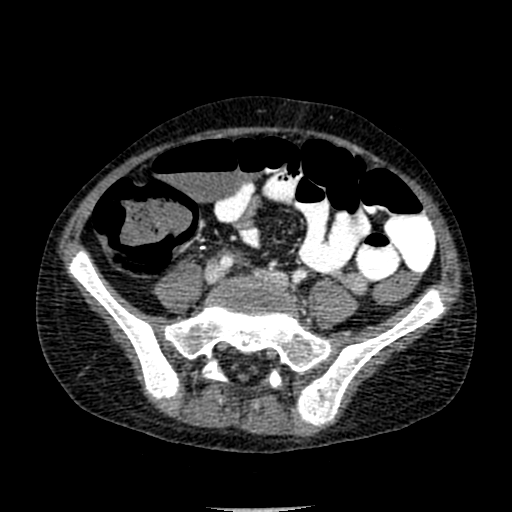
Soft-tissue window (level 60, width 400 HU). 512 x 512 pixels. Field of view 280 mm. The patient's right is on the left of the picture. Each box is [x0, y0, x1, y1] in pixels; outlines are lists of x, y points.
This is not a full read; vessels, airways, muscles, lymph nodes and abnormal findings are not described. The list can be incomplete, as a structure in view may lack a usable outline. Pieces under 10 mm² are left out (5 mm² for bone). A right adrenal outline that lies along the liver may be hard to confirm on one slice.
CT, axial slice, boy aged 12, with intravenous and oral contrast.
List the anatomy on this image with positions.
- Large intestine: outline 254,135 319,137 356,153 364,161 364,167 357,179 355,207 348,210 335,206 326,187 301,169 292,169 285,164 269,166 228,195 202,203 198,210 197,231 175,249 173,261 162,273 137,277 119,271 111,263 92,220 94,204 111,184 166,148 195,140; outline 402,268 409,269 419,276 417,283 407,298 402,303 396,306 385,305 374,301 372,298 373,287 376,284 387,280; 58.0 cm²
- Small intestine: outline 284,165 289,171 300,170 324,188 327,201 334,209 350,214 358,209 359,181 364,172 379,167 395,173 419,199 435,233 435,249 425,270 418,272 400,260 391,273 373,282 365,293 358,294 302,260 299,252 307,225 304,217 292,206 274,201 256,213 260,237 256,248 245,243 231,223 217,219 216,202 227,199 245,184 256,182 265,170; 44.4 cm²
- Bones: outline 80,252 86,255 110,295 129,313 150,326 161,353 177,378 177,388 172,395 157,397 147,389 142,366 132,342 114,317 71,272 70,265; outline 211,307 248,316 285,314 305,331 328,342 329,353 303,371 297,371 282,361 278,352 271,347 245,351 226,341 217,342 208,355 201,353 189,358 166,337 166,328 193,318; [205, 362, 224, 380]; [270, 372, 280, 385]; outline 432,290 439,295 443,307 437,316 396,338 371,356 348,382 331,418 314,424 302,417 299,410 302,392 330,368 347,346 375,338 390,330
- Skin surface: outline 254,95 331,104 365,117 411,151 451,208 471,267 476,304 475,341 461,387 443,408 432,415 396,431 323,447 281,453 227,452 168,442 97,417 72,400 49,368 36,326 36,287 46,241 64,207 118,154 161,123 202,104